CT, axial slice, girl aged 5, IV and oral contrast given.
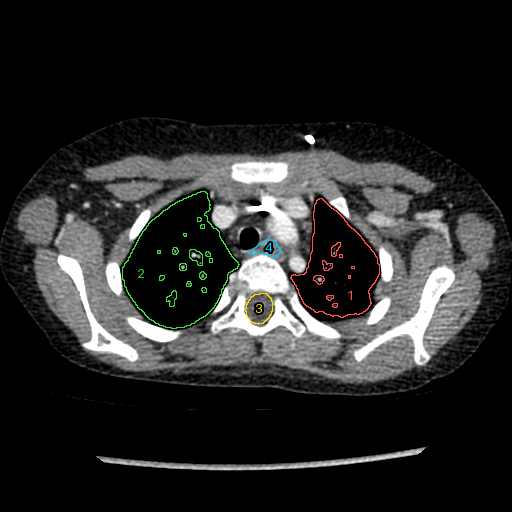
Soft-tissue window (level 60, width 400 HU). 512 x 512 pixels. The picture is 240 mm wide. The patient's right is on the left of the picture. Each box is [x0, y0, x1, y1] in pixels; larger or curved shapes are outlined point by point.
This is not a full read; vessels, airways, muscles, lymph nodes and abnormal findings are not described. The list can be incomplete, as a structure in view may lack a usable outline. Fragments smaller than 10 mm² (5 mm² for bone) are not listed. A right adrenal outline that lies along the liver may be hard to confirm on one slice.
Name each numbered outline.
1: left lung
2: right lung
3: vertebral canal
4: esophagus
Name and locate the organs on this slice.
Right lung: outline 200,191 207,193 210,204 210,209 204,214 207,220 219,231 239,264 228,273 217,302 205,316 184,327 165,327 149,319 137,307 124,286 122,267 152,219 175,202 with a hole 191,249 202,255 201,265 189,256; area 21.9 cm²
Vertebral canal: [245, 293, 272, 324]
Esophagus: [249, 239, 280, 257]
Left lung: outline 319,198 344,218 377,257 379,274 368,291 371,303 362,313 340,317 315,312 303,303 290,278 293,274 303,274 308,266 314,232 314,204; area 13.8 cm²
Bone: outline 60,255 73,258 78,263 82,271 88,305 95,320 110,335 132,348 137,354 136,359 132,361 115,352 97,351 84,346 85,343 88,343 92,339 91,326 83,302 79,295 80,292 71,276 61,268 57,261; [106, 263, 120, 293]; [129, 210, 150, 238]; outline 131,318 141,320 143,322 161,328 168,332 171,332 175,336 169,341 157,341 151,339 137,331 129,323 129,320; outline 239,295 242,295 245,300 244,313 250,322 255,326 261,328 268,323 275,312 275,303 277,300 279,300 290,314 305,328 305,334 302,334 298,337 284,325 277,325 262,334 259,333 256,335 251,334 243,328 229,326 213,331 212,324 230,310; [216, 288, 229, 310]; [232, 162, 286, 183]; [238, 255, 287, 292]; outline 294,294 296,295 299,304 314,319 332,328 337,334 337,336 333,338 327,338 325,336 310,331 307,328 304,321 292,307 291,298; [331, 198, 347, 214]; outline 441,267 449,269 453,273 454,279 449,287 440,295 422,336 422,345 428,355 428,359 417,363 414,358 414,339 408,333 402,333 392,336 378,344 358,361 354,355 356,351 381,335 408,322 415,316 419,310 421,295 430,274; [368, 298, 389, 324]; [379, 249, 392, 280]
Body surface (skin): outline 137,117 166,117 209,124 362,121 404,132 469,172 510,224 510,300 484,340 463,364 431,383 394,394 322,396 267,388 187,386 115,377 81,367 51,345 1,280 1,223 24,185 53,153 99,128